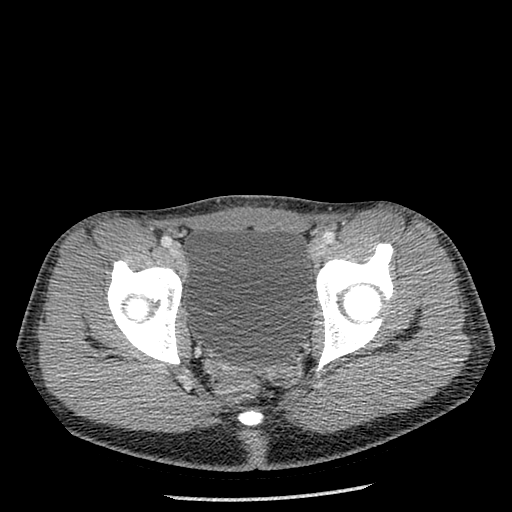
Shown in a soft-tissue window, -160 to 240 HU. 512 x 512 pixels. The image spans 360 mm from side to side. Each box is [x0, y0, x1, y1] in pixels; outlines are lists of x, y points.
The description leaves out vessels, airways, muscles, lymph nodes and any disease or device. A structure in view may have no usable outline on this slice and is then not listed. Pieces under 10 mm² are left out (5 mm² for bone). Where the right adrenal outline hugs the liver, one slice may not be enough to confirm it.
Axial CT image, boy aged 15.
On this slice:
[{"structure": "head of the right femur", "location": ["outline 136,299 141,300 146,306 145,316 141,319 134,319 127,312 127,305 132,300"], "area": "area 1.6 cm²"},
{"structure": "bladder", "location": ["outline 272,228 296,232 307,244 314,284 313,323 297,353 284,363 254,368 222,365 198,342 184,312 188,278 184,250 186,238 198,230"], "area": "area 79.8 cm²"},
{"structure": "rectum", "location": ["outline 234,378 250,378 259,381 266,388 267,395 265,399 260,403 250,407 233,407 220,401 212,391 213,386 221,380"], "area": "area 6.6 cm²"},
{"structure": "head of the left femur", "location": ["outline 361,285 373,289 379,296 379,309 377,313 373,317 364,320 353,318 346,311 344,303 347,293 352,288"], "area": "area 5.0 cm²"},
{"structure": "remaining bones", "location": ["outline 118,261 125,262 134,272 148,268 168,268 179,278 181,295 174,330 179,358 177,363 147,355 130,342 116,323 108,304 108,289 114,264 with a hole 130,293 139,299 150,297 159,300 161,304 156,314 145,322 128,319 121,312 120,305", "outline 245,412 257,412 260,414 261,417 258,422 254,424 247,424 242,422 239,417", "outline 379,244 388,244 392,250 388,264 393,285 391,295 386,297 377,285 362,282 340,290 336,294 335,303 339,312 352,323 370,319 380,320 381,323 374,336 363,346 320,367 325,328 316,288 318,274 334,259 364,264 375,253"]},
{"structure": "body surface (skin)", "location": ["outline 235,194 289,196 318,202 381,200 405,206 436,224 463,258 493,337 489,359 468,397 433,421 373,449 335,461 281,471 217,473 173,467 110,451 71,432 42,396 18,348 18,335 34,283 53,244 69,228 100,212 157,210"]}]